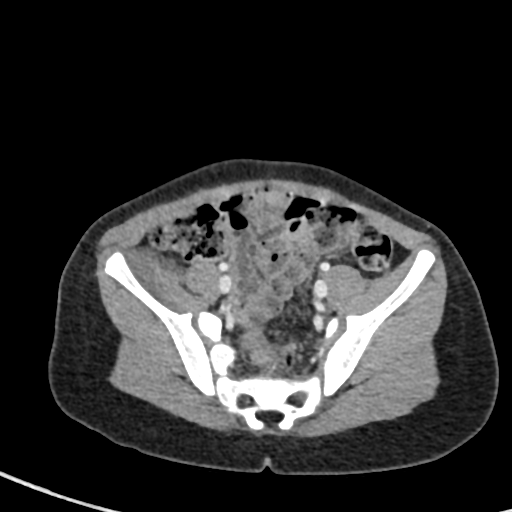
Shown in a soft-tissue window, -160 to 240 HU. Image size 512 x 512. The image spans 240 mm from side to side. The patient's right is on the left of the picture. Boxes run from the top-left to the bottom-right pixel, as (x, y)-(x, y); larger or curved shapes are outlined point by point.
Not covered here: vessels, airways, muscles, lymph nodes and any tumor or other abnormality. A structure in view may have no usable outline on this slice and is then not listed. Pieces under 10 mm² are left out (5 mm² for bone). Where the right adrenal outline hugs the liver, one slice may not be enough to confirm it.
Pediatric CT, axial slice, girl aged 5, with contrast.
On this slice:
Large bowel: outline (197, 201) (213, 205) (220, 214) (228, 239) (228, 253) (223, 259) (199, 259) (185, 262) (174, 251) (155, 249) (148, 243) (146, 235) (154, 224) (173, 219) (187, 204); outline (247, 320) (254, 320) (263, 329) (267, 339) (267, 341) (263, 345) (252, 348) (240, 347) (240, 331) (243, 324); outline (365, 222) (379, 227) (385, 231) (392, 240) (393, 253) (391, 261) (388, 267) (382, 271) (373, 271) (362, 267) (352, 254) (350, 248) (351, 237) (355, 230). Small bowel: outline (260, 184) (349, 206) (360, 211) (365, 219) (351, 232) (347, 248) (326, 253) (320, 258) (312, 273) (293, 290) (276, 316) (264, 323) (254, 317) (238, 323) (227, 305) (231, 288) (230, 238) (222, 212) (215, 202). Rectum at outline (278, 345) (286, 345) (292, 348) (295, 354) (294, 370) (291, 373) (284, 375) (270, 375) (258, 370) (249, 358) (250, 352) (258, 348). The bone is at outline (116, 252) (122, 255) (136, 281) (157, 302) (177, 314) (192, 315) (190, 324) (201, 340) (208, 359) (216, 344) (223, 344) (233, 351) (233, 359) (226, 367) (227, 378) (237, 382) (265, 379) (292, 383) (316, 377) (320, 395) (314, 410) (295, 418) (287, 429) (283, 429) (279, 426) (285, 416) (282, 411) (258, 408) (254, 416) (262, 426) (258, 429) (250, 427) (241, 413) (230, 411) (220, 400) (216, 383) (221, 376) (210, 359) (214, 393) (204, 393) (191, 380) (173, 338) (159, 316) (106, 273) (106, 262) with a hole (299, 389) (308, 392) (304, 405) (294, 408) (285, 404) (286, 397) with a hole (241, 392) (250, 394) (258, 406) (239, 410) (235, 406) (235, 397); outline (201, 312) (210, 313) (220, 320) (221, 328) (220, 338) (218, 341) (212, 340) (205, 335) (200, 329) (198, 319); outline (421, 250) (427, 250) (434, 256) (422, 280) (377, 327) (349, 376) (334, 392) (329, 395) (324, 394) (324, 365) (329, 351) (347, 329) (347, 316) (367, 313) (390, 296) (408, 274); (326, 319)-(337, 337). The body surface (skin) is at outline (231, 158) (301, 161) (333, 169) (429, 221) (451, 241) (481, 296) (498, 364) (498, 388) (493, 408) (483, 426) (469, 440) (428, 465) (396, 473) (322, 479) (271, 474) (237, 475) (151, 459) (106, 439) (60, 408) (49, 384) (48, 359) (60, 279) (83, 234) (102, 215) (147, 190) (199, 166).